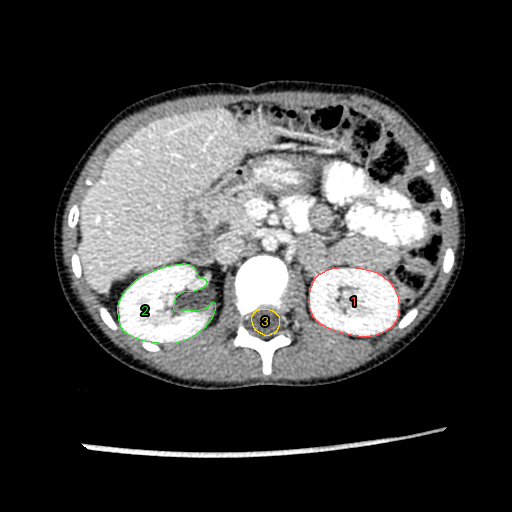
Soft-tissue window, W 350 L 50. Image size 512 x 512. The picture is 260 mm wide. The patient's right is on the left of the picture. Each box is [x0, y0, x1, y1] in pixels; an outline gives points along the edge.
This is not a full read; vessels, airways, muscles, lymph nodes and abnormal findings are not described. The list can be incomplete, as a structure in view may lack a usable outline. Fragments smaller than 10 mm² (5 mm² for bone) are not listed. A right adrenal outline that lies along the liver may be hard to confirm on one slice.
Pediatric CT, axial slice, girl aged 10, with intravenous and oral contrast.
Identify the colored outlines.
1: left kidney
2: right kidney
3: spinal canal
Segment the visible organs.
- Spinal canal: outline 259,309 272,310 279,316 279,326 274,333 264,335 254,329 251,321 251,316 253,312
- Liver: outline 211,108 227,109 240,122 274,125 275,142 268,149 247,152 205,189 185,201 184,247 178,259 115,279 105,297 98,294 84,275 78,253 82,238 80,207 100,178 106,158 127,137 151,122
- Stomach: outline 270,153 306,153 317,157 321,164 311,188 299,193 278,193 269,191 257,184 252,177 249,161
- Pancreas: outline 251,190 257,191 259,196 247,200 244,205 244,210 248,217 255,223 253,229 248,232 233,232 223,237 216,237 214,235 212,223 213,210 221,203 231,199 238,194
- Duodenum: outline 240,164 246,168 250,177 250,183 238,191 228,193 211,202 207,208 207,217 212,227 211,261 207,264 196,264 188,261 186,259 187,204 208,192 226,174
- Small intestine: outline 335,158 350,161 374,183 400,192 427,221 426,236 404,248 387,269 337,264 310,275 296,255 294,225 278,205 278,199 288,194 317,196 322,185 323,164
- Large intestine: outline 241,100 267,100 302,106 348,104 368,112 401,139 437,196 444,228 436,271 412,305 402,304 390,272 405,250 429,237 431,225 422,210 396,187 372,179 346,157 339,144 324,135 272,121 237,118 234,108
- Right kidney: outline 182,263 193,266 197,274 207,282 200,289 180,293 175,298 173,309 198,310 214,302 214,313 206,326 192,337 175,343 145,341 124,332 119,324 117,305 125,290 144,274
- Left kidney: outline 338,267 371,270 392,284 398,296 399,309 397,319 390,328 375,335 358,336 335,331 315,320 308,301 312,282 318,274
- Bones: [68, 207, 78, 226]; [72, 255, 81, 276]; [100, 309, 115, 329]; [143, 342, 158, 351]; outline 240,328 243,328 250,335 264,342 268,342 280,335 289,339 288,344 278,347 274,350 271,357 271,371 269,373 265,373 263,371 262,357 255,349 250,347 244,347 241,345 236,345 234,343; outline 255,256 271,256 280,260 285,265 288,277 287,282 279,295 277,303 261,304 254,310 243,313 237,305 239,297 236,293 236,276 242,265; [399, 310, 417, 327]; [441, 189, 451, 207]; [443, 250, 453, 271]
- Skin surface: outline 274,80 307,80 368,88 392,100 420,126 447,163 461,196 465,244 457,279 440,310 410,344 381,365 344,381 312,387 265,386 206,391 154,379 106,352 83,327 63,293 56,270 53,240 56,209 62,190 98,133 131,104 159,92 192,84 223,82 248,85